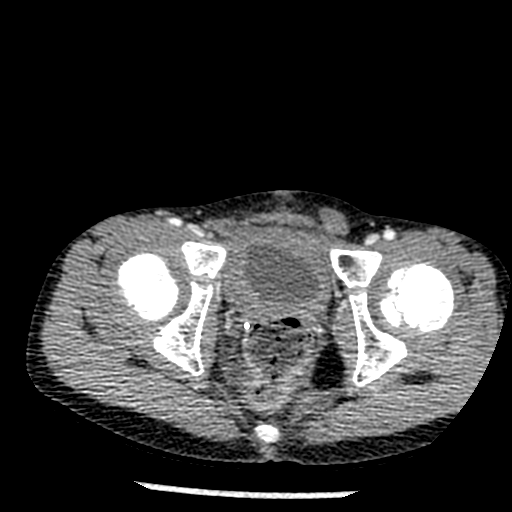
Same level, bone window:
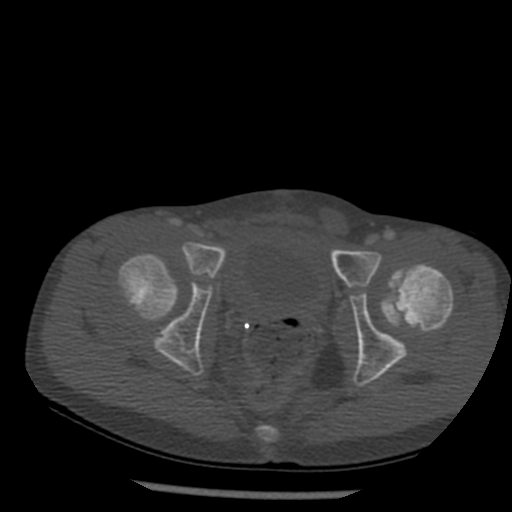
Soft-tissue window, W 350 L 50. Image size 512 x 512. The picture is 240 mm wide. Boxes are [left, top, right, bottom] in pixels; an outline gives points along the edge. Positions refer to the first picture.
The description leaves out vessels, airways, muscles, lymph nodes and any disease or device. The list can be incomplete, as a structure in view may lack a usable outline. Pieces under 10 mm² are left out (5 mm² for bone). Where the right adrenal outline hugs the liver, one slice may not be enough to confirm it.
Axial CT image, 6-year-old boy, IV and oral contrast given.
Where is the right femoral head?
Outline 144,252 154,254 164,262 178,288 177,297 170,311 161,319 155,321 146,319 126,302 117,282 119,267 132,256.
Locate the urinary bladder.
Outline 261,227 288,230 315,252 331,280 331,291 324,305 309,311 266,313 250,309 233,299 223,277 228,252 243,232.
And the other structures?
Rectum: outline 288,316 303,316 312,322 315,331 313,354 288,399 275,409 261,409 245,400 238,386 241,333 255,320
Left femoral head: outline 413,263 426,264 438,270 451,285 453,291 451,314 444,324 436,329 415,330 396,327 388,323 382,313 381,301 390,276 399,267
Other bones: outline 191,282 196,283 202,289 206,289 209,285 212,287 212,294 200,332 199,358 203,371 198,375 193,375 190,371 183,369 168,359 157,351 153,344 153,340 161,335 159,333 161,328 187,309 192,294; outline 186,242 202,243 206,245 217,245 225,250 224,260 216,274 212,278 209,277 206,272 200,275 196,275 190,271 184,253 181,249; [256, 425, 277, 441]; outline 333,249 377,252 381,256 379,265 367,285 363,287 359,285 348,287 335,272 332,266 330,252; outline 362,292 366,294 367,310 375,328 402,342 407,354 379,377 359,386 352,379 358,359 358,337 349,297 351,295 357,296
Skin surface: outline 282,189 319,192 376,214 426,222 460,232 486,246 510,271 510,301 491,355 465,402 434,438 406,453 343,465 207,461 166,453 121,437 73,413 41,391 30,374 26,359 29,325 50,267 75,237 105,218 130,210 196,205